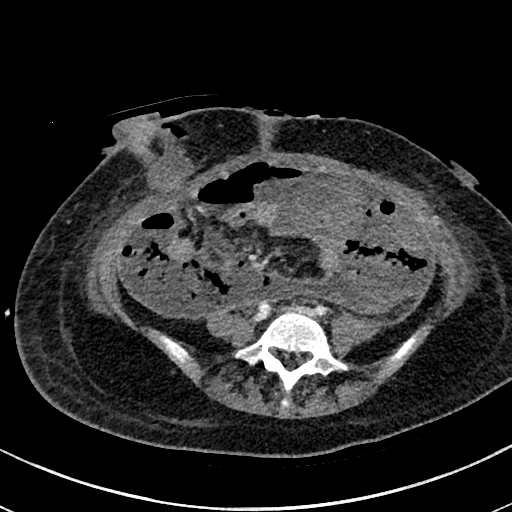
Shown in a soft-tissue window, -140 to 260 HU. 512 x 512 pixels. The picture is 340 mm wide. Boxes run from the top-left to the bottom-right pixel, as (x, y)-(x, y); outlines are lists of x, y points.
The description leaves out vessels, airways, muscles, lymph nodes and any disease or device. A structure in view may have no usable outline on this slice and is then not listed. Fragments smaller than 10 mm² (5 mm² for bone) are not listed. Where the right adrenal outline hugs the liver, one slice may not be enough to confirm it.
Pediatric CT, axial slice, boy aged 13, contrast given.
Anatomy:
- Small bowel: outline (177, 238) (186, 238) (190, 241) (193, 246) (194, 251) (191, 256) (186, 260) (175, 259) (168, 253) (169, 244); outline (258, 200) (272, 201) (278, 204) (276, 216) (269, 225) (261, 225) (252, 220) (241, 227) (237, 227) (220, 219) (221, 215) (230, 208) (238, 205) (250, 204); outline (323, 250) (333, 250) (337, 256) (336, 264) (333, 267) (326, 270) (322, 269) (318, 264) (319, 254)
- Bone: (164, 338)-(186, 360); outline (291, 313) (305, 316) (320, 327) (331, 356) (343, 364) (345, 369) (334, 368) (326, 374) (305, 373) (289, 389) (286, 389) (280, 375) (276, 371) (268, 370) (262, 359) (259, 358) (254, 363) (250, 363) (236, 355) (239, 351) (256, 343) (277, 318) with a hole (274, 345) (285, 349) (298, 347) (304, 351) (308, 350) (313, 357) (289, 372) (267, 350); (394, 338)-(414, 358)
- Body surface (skin): outline (208, 106) (364, 120) (388, 128) (469, 172) (481, 192) (511, 221) (511, 382) (433, 423) (375, 443) (305, 459) (151, 447) (92, 429) (51, 405) (33, 385) (22, 365) (11, 313) (24, 264) (37, 237) (60, 205) (96, 166) (114, 125) (120, 119) (142, 112) (172, 116) (183, 110)